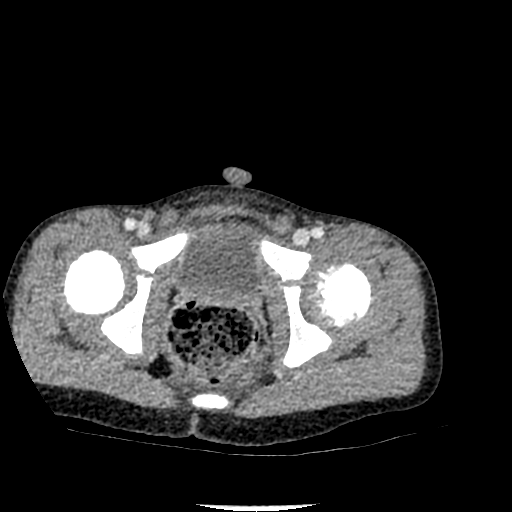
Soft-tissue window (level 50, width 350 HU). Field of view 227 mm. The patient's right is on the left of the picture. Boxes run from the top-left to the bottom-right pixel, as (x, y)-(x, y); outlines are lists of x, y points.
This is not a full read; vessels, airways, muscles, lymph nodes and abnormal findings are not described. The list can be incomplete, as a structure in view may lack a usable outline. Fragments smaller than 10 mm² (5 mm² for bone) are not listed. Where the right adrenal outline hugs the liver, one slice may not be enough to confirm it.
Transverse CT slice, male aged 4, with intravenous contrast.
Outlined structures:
[{"structure": "right proximal femur", "location": ["outline (91, 251) (104, 251) (112, 255) (119, 263) (122, 273) (123, 292) (121, 298) (113, 308) (100, 313) (79, 311) (69, 304) (64, 295) (64, 285) (70, 266) (83, 254)"], "area": "6.0 cm²"},
{"structure": "rectum", "location": ["outline (194, 298) (239, 305) (254, 317) (259, 326) (259, 362) (220, 387) (206, 387) (194, 380) (176, 362) (164, 342) (164, 324) (169, 311) (182, 301)"], "area": "13.3 cm²"},
{"structure": "urinary bladder", "location": ["outline (216, 223) (246, 225) (256, 231) (265, 276) (264, 291) (256, 300) (229, 302) (197, 297) (183, 293) (176, 287) (176, 266) (190, 232)"], "area": "11.9 cm²"},
{"structure": "left femoral head", "location": ["outline (344, 265) (358, 269) (366, 277) (369, 284) (370, 300) (364, 314) (344, 325) (338, 326) (329, 315) (322, 312) (324, 299) (317, 284) (320, 271) (325, 271) (331, 266) (339, 269)"], "area": "4.9 cm²"},
{"structure": "other bones", "location": ["outline (139, 276) (149, 278) (151, 282) (141, 321) (141, 349) (137, 353) (128, 353) (116, 345) (103, 332) (102, 324) (107, 317) (121, 310) (133, 299) (138, 288) (137, 279)", "outline (176, 234) (184, 234) (186, 236) (186, 240) (183, 247) (174, 257) (162, 263) (153, 271) (143, 269) (138, 264) (133, 254) (133, 250) (135, 248) (163, 240)", "(194, 394)-(226, 407)", "outline (265, 241) (291, 250) (308, 254) (310, 258) (308, 266) (302, 276) (297, 279) (284, 280) (268, 264) (262, 254) (262, 243)", "outline (289, 286) (296, 286) (299, 289) (299, 308) (303, 318) (308, 323) (318, 327) (330, 338) (330, 343) (326, 349) (303, 363) (292, 367) (284, 362) (284, 357) (290, 341) (290, 319) (284, 289)"]},
{"structure": "skin surface", "location": ["outline (231, 171) (245, 174) (263, 190) (296, 204) (382, 228) (417, 253) (435, 289) (442, 347) (440, 376) (424, 401) (408, 409) (366, 417) (315, 437) (260, 448) (120, 431) (68, 417) (50, 405) (24, 363) (1, 298) (6, 277) (28, 235) (47, 218) (71, 208) (148, 202) (208, 184)"]}]